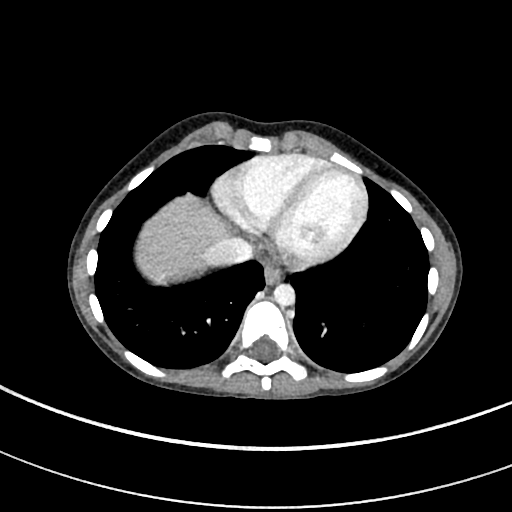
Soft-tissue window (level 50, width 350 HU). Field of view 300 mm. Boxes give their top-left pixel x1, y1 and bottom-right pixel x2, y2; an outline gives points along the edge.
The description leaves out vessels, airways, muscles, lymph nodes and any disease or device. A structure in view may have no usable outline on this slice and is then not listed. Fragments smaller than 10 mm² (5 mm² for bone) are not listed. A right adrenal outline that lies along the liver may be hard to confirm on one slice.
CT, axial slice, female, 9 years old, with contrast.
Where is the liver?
Outline [184, 194, 205, 200, 236, 227, 239, 234, 216, 241, 205, 249, 204, 273, 160, 285, 140, 271, 135, 259, 136, 242, 146, 221].
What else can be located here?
- Right lung: outline [201, 146, 227, 146, 243, 150, 249, 156, 216, 175, 202, 195, 191, 191, 175, 195, 144, 219, 131, 243, 131, 266, 143, 284, 171, 289, 252, 261, 261, 267, 264, 284, 245, 307, 235, 333, 216, 358, 192, 367, 163, 367, 130, 350, 109, 327, 96, 294, 98, 245, 114, 211, 130, 192, 171, 158]
- Heart: outline [282, 152, 317, 156, 357, 173, 363, 181, 368, 200, 363, 223, 339, 254, 296, 271, 280, 265, 221, 213, 210, 197, 211, 184, 225, 171, 260, 154]
- Spinal canal: x1=249 y1=338 x2=278 y2=362
- Esophagus: x1=264 y1=266 x2=284 y2=284
- Left lung: outline [367, 179, 386, 191, 410, 216, 419, 231, 429, 266, 427, 301, 417, 326, 401, 351, 375, 367, 344, 372, 320, 365, 300, 346, 294, 333, 296, 291, 291, 277, 332, 261, 349, 246, 368, 216]
- Bones: x1=86 y1=250 x2=97 y2=274; x1=89 y1=295 x2=102 y2=321; x1=96 y1=209 x2=111 y2=231; outline [126, 352, 130, 352, 147, 362, 160, 371, 163, 375, 155, 376, 147, 374, 142, 371, 126, 357]; x1=128 y1=168 x2=152 y2=189; outline [240, 355, 255, 360, 263, 365, 267, 365, 270, 362, 278, 360, 281, 357, 285, 356, 292, 362, 301, 366, 305, 371, 305, 376, 297, 380, 288, 372, 281, 369, 266, 376, 270, 379, 270, 387, 268, 389, 264, 389, 262, 387, 261, 381, 266, 375, 254, 373, 248, 369, 234, 371, 229, 376, 225, 377, 222, 373, 226, 367, 235, 361]; x1=242 y1=301 x2=288 y2=350; x1=250 y1=137 x2=270 y2=151; x1=331 y1=153 x2=361 y2=173; outline [382, 367, 386, 370, 383, 374, 372, 380, 351, 382, 346, 379, 346, 376, 350, 374, 356, 374]; x1=392 y1=190 x2=411 y2=211; x1=409 y1=315 x2=428 y2=348; x1=421 y1=228 x2=434 y2=250; x1=428 y1=268 x2=438 y2=293
- Skin surface: outline [205, 112, 226, 112, 262, 122, 309, 120, 332, 126, 399, 170, 442, 213, 459, 246, 461, 284, 455, 305, 438, 338, 409, 369, 368, 391, 305, 401, 277, 403, 201, 398, 161, 389, 134, 377, 93, 341, 74, 309, 67, 281, 70, 246, 81, 219, 102, 188, 147, 144, 177, 122]